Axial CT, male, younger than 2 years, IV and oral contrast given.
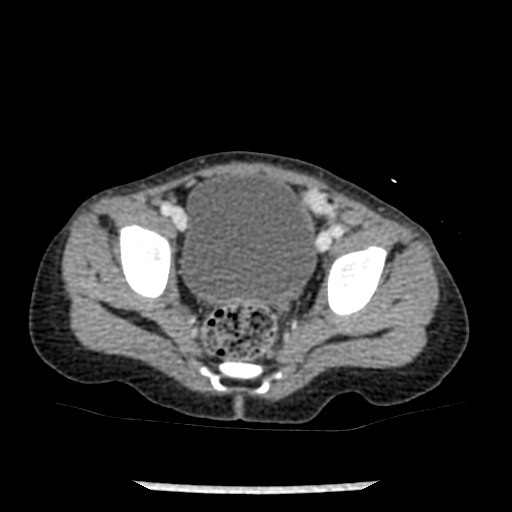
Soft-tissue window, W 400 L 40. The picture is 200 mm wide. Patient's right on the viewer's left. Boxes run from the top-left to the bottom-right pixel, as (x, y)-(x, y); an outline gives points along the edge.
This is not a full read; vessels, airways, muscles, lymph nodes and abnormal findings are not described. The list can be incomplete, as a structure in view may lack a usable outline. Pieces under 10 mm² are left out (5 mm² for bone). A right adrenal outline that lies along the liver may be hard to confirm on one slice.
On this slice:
| Label | Position |
|---|---|
| Large intestine | (274, 301)-(291, 312); (300, 189)-(340, 217) |
| Urinary bladder | outline (234, 173) (257, 174) (280, 181) (295, 194) (313, 222) (313, 270) (295, 293) (281, 301) (243, 299) (215, 302) (197, 295) (184, 280) (182, 257) (189, 228) (188, 197) (201, 182) |
| Rectum | outline (236, 302) (260, 304) (271, 310) (276, 317) (277, 330) (273, 343) (264, 354) (256, 358) (244, 360) (219, 358) (209, 353) (202, 342) (202, 326) (208, 315) (221, 306) |
| Skeleton | outline (132, 225) (156, 233) (165, 239) (168, 244) (170, 263) (167, 280) (162, 292) (156, 297) (143, 296) (134, 290) (126, 279) (121, 261) (120, 236) (123, 228); (201, 368)-(224, 390); (220, 362)-(261, 377); outline (371, 246) (379, 247) (386, 253) (376, 288) (369, 300) (360, 309) (349, 314) (337, 314) (328, 302) (327, 289) (330, 270) (335, 261) (342, 256) (365, 250) |
| Outer skin contour | outline (223, 151) (263, 152) (315, 164) (371, 192) (425, 230) (455, 281) (468, 321) (467, 340) (461, 356) (440, 383) (425, 394) (398, 405) (379, 405) (356, 397) (342, 397) (311, 419) (296, 424) (227, 422) (171, 411) (122, 385) (75, 381) (54, 370) (41, 358) (29, 331) (31, 292) (48, 245) (69, 217) (86, 200) (103, 190) (190, 158) |